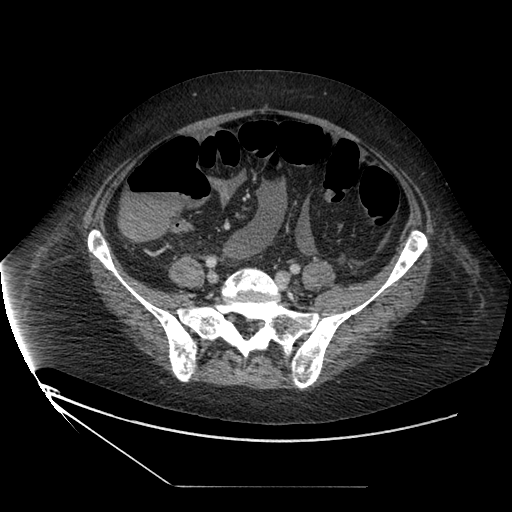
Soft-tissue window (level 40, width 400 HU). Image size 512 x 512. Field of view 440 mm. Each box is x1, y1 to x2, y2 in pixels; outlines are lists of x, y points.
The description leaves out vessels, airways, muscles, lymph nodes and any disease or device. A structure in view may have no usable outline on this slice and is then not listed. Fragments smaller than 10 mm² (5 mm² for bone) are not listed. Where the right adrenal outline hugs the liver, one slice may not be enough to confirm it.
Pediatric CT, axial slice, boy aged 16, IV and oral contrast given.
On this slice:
Large intestine: outline [182, 133, 198, 140, 197, 164, 210, 181, 209, 198, 180, 210, 164, 232, 152, 239, 137, 241, 123, 236, 118, 229, 118, 212, 124, 180, 153, 149]; outline [281, 119, 308, 121, 324, 126, 332, 132, 334, 145, 343, 137, 351, 138, 357, 143, 360, 150, 357, 179, 354, 187, 342, 201, 328, 201, 321, 190, 322, 174, 334, 146, 321, 161, 316, 160, 304, 167, 288, 165, 280, 157, 276, 146, 277, 126]; outline [369, 164, 381, 166, 391, 172, 396, 178, 400, 188, 400, 203, 396, 212, 385, 222, 380, 224, 376, 224, 367, 217, 358, 199, 360, 177, 364, 168]
Small intestine: outline [178, 214, 186, 218, 192, 224, 192, 228, 186, 231, 172, 233, 170, 232, 170, 227]; outline [250, 118, 273, 118, 276, 120, 274, 158, 277, 165, 273, 166, 248, 153, 243, 153, 241, 164, 235, 168, 226, 166, 218, 166, 212, 169, 205, 168, 200, 162, 203, 138, 217, 128, 226, 128, 235, 132, 241, 122]; outline [213, 177, 222, 181, 230, 194, 229, 201, 224, 207, 222, 206, 220, 198, 214, 188, 212, 179]
Bones: outline [93, 230, 97, 230, 103, 236, 111, 261, 121, 278, 146, 301, 170, 313, 195, 343, 194, 363, 196, 368, 194, 374, 186, 381, 179, 379, 172, 370, 168, 338, 160, 321, 89, 249, 87, 240, 90, 232]; outline [415, 230, 426, 237, 425, 248, 403, 275, 336, 328, 325, 349, 318, 376, 305, 387, 295, 384, 292, 361, 311, 331, 302, 333, 288, 354, 280, 343, 271, 338, 264, 348, 255, 348, 245, 356, 221, 336, 203, 338, 183, 323, 177, 313, 181, 308, 210, 307, 216, 310, 218, 306, 248, 302, 274, 302, 294, 312, 316, 313, 320, 319, 326, 317, 325, 314, 349, 311, 368, 300, 386, 282, 406, 240] with a hole [229, 311, 247, 319, 263, 319, 266, 323, 247, 341, 224, 319, 222, 315]; outline [244, 269, 255, 269, 263, 272, 272, 280, 277, 288, 277, 291, 275, 293, 270, 293, 268, 291, 261, 290, 252, 291, 249, 289, 241, 289, 231, 295, 227, 294, 225, 296, 227, 300, 224, 299, 222, 289, 225, 285, 225, 282, 230, 276]
Skin surface: outline [226, 70, 291, 70, 337, 80, 382, 104, 421, 141, 469, 222, 509, 278, 509, 295, 499, 333, 488, 360, 481, 368, 419, 399, 364, 417, 326, 425, 305, 423, 260, 427, 167, 411, 56, 371, 34, 372, 28, 366, 1, 298, 0, 259, 36, 225, 96, 145, 126, 114, 179, 82]